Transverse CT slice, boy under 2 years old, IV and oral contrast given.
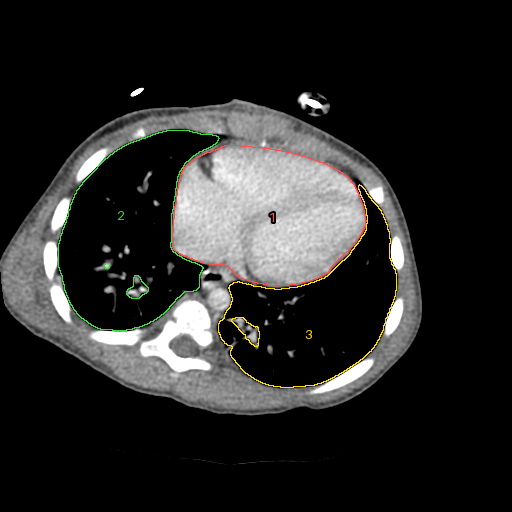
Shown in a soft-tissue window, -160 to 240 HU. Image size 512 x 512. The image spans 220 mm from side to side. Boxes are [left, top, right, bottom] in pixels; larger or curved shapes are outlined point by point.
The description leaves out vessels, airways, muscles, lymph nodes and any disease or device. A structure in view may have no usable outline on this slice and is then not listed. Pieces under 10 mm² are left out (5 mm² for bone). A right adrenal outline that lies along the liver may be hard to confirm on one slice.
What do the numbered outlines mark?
1: heart
2: right lung
3: left lung
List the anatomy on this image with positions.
- Vertebral canal: [172, 335, 196, 357]
- Right lung: outline 166,130 189,130 219,138 184,164 177,177 171,214 170,246 178,255 203,267 199,287 185,291 163,314 147,324 126,330 97,328 73,309 58,267 58,243 70,204 82,182 110,154 130,142 with a hole 135,275 148,288 138,298 126,293 133,286
- Left lung: outline 359,184 383,214 390,238 389,257 396,273 395,296 379,339 362,359 321,383 280,387 254,379 231,357 232,347 224,343 218,332 218,323 232,300 229,285 239,281 280,289 300,286 326,276 350,253 366,229 366,209 with a hole 236,317 242,317 258,328 256,346 231,320
- Heart: outline 224,145 291,152 323,162 351,180 363,206 365,226 350,249 327,273 301,283 267,285 243,279 226,265 203,263 173,249 174,206 180,174 196,157
- Esophagus: [201, 269, 229, 287]
- Bone: [43, 242, 56, 278]; [50, 285, 69, 321]; [51, 199, 68, 229]; [77, 150, 105, 180]; outline 135,330 139,331 137,335 138,338 132,344 109,344 98,341 91,336 93,333 99,331 131,332; outline 188,301 198,302 206,310 209,317 209,327 206,330 211,335 211,341 203,346 189,333 180,332 168,342 168,347 178,357 202,360 209,365 209,368 190,368 176,371 160,356 145,356 140,349 143,343 154,340 169,321 175,323 177,320 174,315 175,310 181,304; outline 365,360 371,360 372,363 368,369 360,376 339,387 327,391 314,392 314,390 323,386; [371, 189, 382, 201]; [386, 299, 402, 334]; [391, 237, 403, 268]
- Body surface (skin): outline 233,100 292,116 356,150 383,175 401,209 419,282 419,324 401,356 368,387 340,403 319,408 299,406 277,412 241,414 217,412 168,396 139,391 32,332 6,305 1,257 69,156 90,135 109,122 139,110 192,108